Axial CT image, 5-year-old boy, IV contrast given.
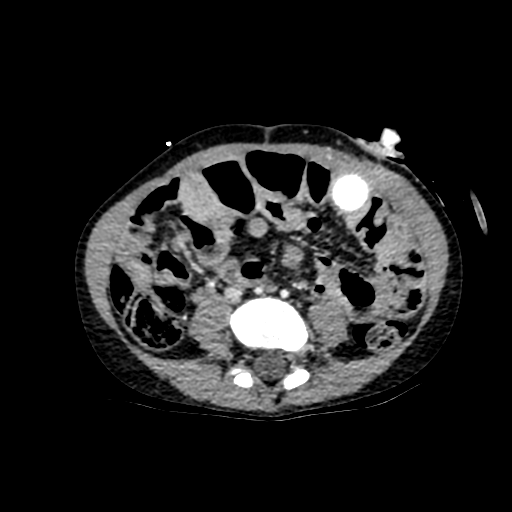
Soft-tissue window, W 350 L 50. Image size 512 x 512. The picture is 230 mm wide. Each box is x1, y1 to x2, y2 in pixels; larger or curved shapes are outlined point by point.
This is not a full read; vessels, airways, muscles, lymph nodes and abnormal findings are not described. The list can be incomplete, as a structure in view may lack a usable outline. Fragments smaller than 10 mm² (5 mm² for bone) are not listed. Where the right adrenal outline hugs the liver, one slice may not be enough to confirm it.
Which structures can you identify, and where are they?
Small intestine: outline [252, 148, 294, 152, 321, 162, 336, 173, 358, 174, 371, 181, 386, 198, 389, 209, 405, 220, 421, 251, 426, 284, 423, 304, 405, 317, 379, 316, 354, 321, 339, 302, 314, 295, 316, 254, 324, 254, 365, 276, 376, 274, 376, 256, 364, 248, 333, 205, 316, 205, 306, 200, 294, 205, 313, 212, 322, 220, 323, 227, 319, 232, 284, 232, 257, 212, 254, 215, 267, 223, 265, 232, 260, 236, 242, 232, 230, 245, 229, 254, 239, 261, 254, 257, 264, 263, 269, 280, 265, 283, 237, 286, 200, 264, 192, 251, 189, 234, 177, 221, 182, 212, 180, 203, 167, 205, 151, 216, 155, 228, 147, 247, 152, 250, 164, 248, 174, 253, 189, 270, 191, 285, 186, 288, 172, 283, 142, 286, 136, 282, 116, 259, 115, 253, 124, 225, 137, 203, 176, 174]; x1=282 y1=244 x2=303 y2=269
Large intestine: outline [114, 263, 143, 288, 171, 285, 181, 291, 185, 301, 180, 318, 183, 332, 174, 346, 156, 350, 134, 338, 109, 296, 108, 276]; x1=350 y1=319 x2=407 y2=351
Skeleton: outline [259, 298, 277, 299, 295, 310, 307, 332, 306, 340, 299, 349, 294, 351, 281, 347, 249, 346, 237, 337, 230, 324, 231, 315, 244, 304]; x1=231 y1=369 x2=252 y2=387; x1=283 y1=369 x2=309 y2=389
Outer skin contour: outline [226, 124, 313, 124, 341, 131, 376, 156, 405, 165, 440, 200, 459, 244, 461, 293, 445, 341, 415, 375, 389, 390, 356, 401, 277, 419, 256, 419, 149, 397, 127, 386, 104, 365, 86, 333, 76, 295, 76, 251, 86, 224, 115, 191, 168, 147, 198, 131]